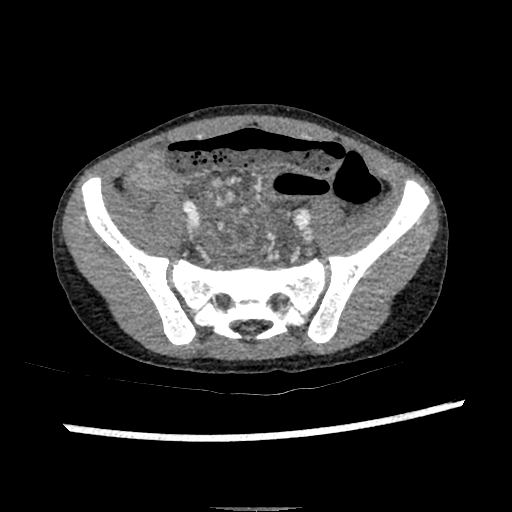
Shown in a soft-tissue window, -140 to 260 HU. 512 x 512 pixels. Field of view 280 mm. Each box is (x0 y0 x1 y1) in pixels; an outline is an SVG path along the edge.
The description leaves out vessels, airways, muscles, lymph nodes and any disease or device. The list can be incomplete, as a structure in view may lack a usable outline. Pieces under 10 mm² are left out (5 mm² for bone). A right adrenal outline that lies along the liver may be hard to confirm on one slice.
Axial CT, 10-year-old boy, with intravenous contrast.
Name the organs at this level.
Small bowel and large bowel.
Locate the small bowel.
Outline M245 126L303 139L337 141L344 146L345 152L327 175L283 166L262 174L254 187L255 199L258 202L269 200L272 204L271 222L262 245L246 255L216 257L201 245L197 232L212 213L234 202L236 195L232 186L243 178L238 174L215 176L195 192L177 189L171 181L165 155L154 147L160 142L208 138Z.
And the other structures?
Large bowel: (123 152 170 203); outline M351 149L357 150L364 157L370 170L381 182L382 192L370 205L355 208L331 196H282L272 193L267 188V174L275 169L296 170L316 177L329 176Z
Bone: outline M93 177L100 179L104 207L119 232L138 250L149 256L168 260L165 278L167 284L195 331L188 343L177 345L170 341L164 332L159 312L141 282L90 223L81 188Z; outline M314 259L324 267L323 288L314 304L306 313L300 314L302 323H287L284 332L268 338L257 337L273 325L271 320L263 318L232 320L228 327L239 334L238 338L216 332L213 325H200L195 320L197 312L187 304L172 280L174 264L180 260L215 271L245 268L269 271L301 266Z with a hole M218 292L229 294L236 303L226 313L206 302Z with a hole M275 292L288 295L293 303L284 316L265 304Z; outline M408 180L414 181L424 190L429 200L428 204L417 221L381 253L357 281L343 307L333 335L322 343L314 341L308 335V329L330 284L331 269L328 259L331 256L346 257L366 247L395 214Z
Body surface (skin): outline M231 104H277L313 112L401 154L428 176L445 209L447 261L441 290L431 313L404 343L383 355L334 367L302 372L210 374L158 367L127 357L96 338L79 320L58 279L52 251L54 216L68 184L96 157L160 124L195 110Z